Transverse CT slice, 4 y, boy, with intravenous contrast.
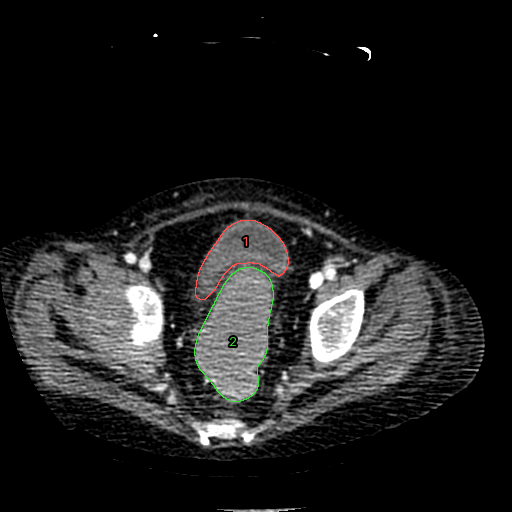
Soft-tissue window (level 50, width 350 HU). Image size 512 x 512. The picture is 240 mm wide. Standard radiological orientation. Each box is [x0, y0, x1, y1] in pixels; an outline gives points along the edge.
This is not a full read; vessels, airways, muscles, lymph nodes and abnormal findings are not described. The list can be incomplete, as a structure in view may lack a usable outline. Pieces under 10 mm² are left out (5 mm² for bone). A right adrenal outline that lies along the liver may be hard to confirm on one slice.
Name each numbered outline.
1: urinary bladder
2: rectum
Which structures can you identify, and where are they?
Rectum: outline 244,267 256,268 269,277 273,299 267,326 267,349 257,367 257,389 246,399 231,401 223,397 199,369 194,348 198,333 223,284 232,273. Urinary bladder at outline 240,220 260,222 280,238 288,257 286,269 278,276 258,263 237,263 223,275 215,289 205,299 197,298 196,280 204,259 223,231. The bones are at [127, 286, 161, 344]; outline 222,419 226,419 230,422 235,420 243,424 243,426 237,427 234,430 233,435 230,435 225,432 216,435 210,435 207,438 207,443 202,443 200,440 200,435 193,424 195,422 199,422 202,424 212,423 215,420; [244, 435, 250, 439]; outline 348,290 359,290 363,296 363,312 359,329 351,345 344,353 329,361 320,361 312,352 310,337 312,315 321,304. Skin surface: outline 218,177 257,178 300,190 369,232 450,271 473,299 483,327 483,355 471,381 433,410 391,429 318,451 269,459 212,461 162,456 111,443 62,421 32,379 1,302 1,245 39,232 95,226 157,192.